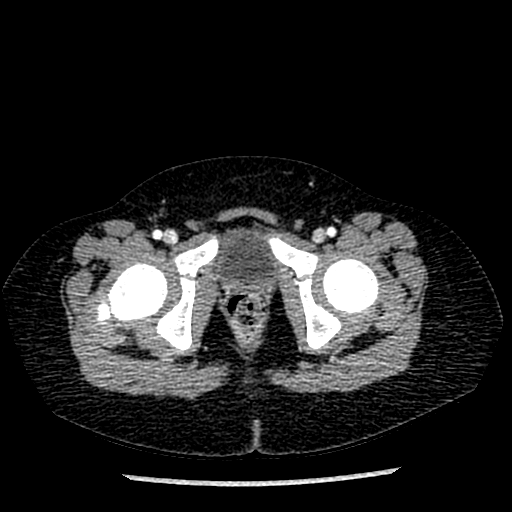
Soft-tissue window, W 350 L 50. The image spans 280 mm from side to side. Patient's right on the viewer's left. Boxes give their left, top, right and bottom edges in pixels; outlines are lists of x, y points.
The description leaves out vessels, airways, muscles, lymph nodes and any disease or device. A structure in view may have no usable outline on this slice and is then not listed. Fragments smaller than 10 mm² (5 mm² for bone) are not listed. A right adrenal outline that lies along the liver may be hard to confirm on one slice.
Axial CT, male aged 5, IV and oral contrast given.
Anatomy:
[{"structure": "right proximal femur", "location": ["outline (135, 265) (147, 265) (162, 274) (167, 290) (163, 303) (155, 312) (147, 316) (121, 320) (112, 315) (99, 319) (98, 310) (100, 304) (107, 298) (120, 275) (129, 267)"]},
{"structure": "urinary bladder", "location": ["outline (238, 229) (253, 230) (263, 238) (277, 270) (277, 275) (271, 283) (254, 287) (234, 286) (225, 284) (218, 278) (216, 264) (224, 239) (230, 232)"]},
{"structure": "rectum", "location": ["outline (244, 289) (257, 293) (265, 302) (266, 307) (263, 323) (257, 334) (249, 341) (244, 340) (235, 332) (228, 321) (225, 312) (225, 305) (229, 296) (238, 290)"]},
{"structure": "left proximal femur", "location": ["outline (343, 260) (356, 260) (362, 263) (370, 269) (375, 277) (377, 284) (375, 299) (363, 310) (351, 312) (338, 309) (330, 302) (325, 293) (324, 276) (327, 270) (336, 262)"]},
{"structure": "other bones", "location": ["outline (182, 278) (192, 280) (195, 288) (190, 324) (191, 343) (190, 346) (184, 350) (172, 345) (156, 330) (158, 321) (180, 301) (182, 295) (182, 286) (180, 281)", "outline (211, 239) (214, 239) (217, 244) (215, 255) (207, 263) (200, 266) (197, 269) (194, 276) (191, 276) (189, 273) (180, 273) (176, 265) (176, 257) (189, 250) (199, 247)", "outline (276, 238) (298, 250) (316, 256) (317, 261) (313, 272) (310, 274) (303, 274) (299, 277) (290, 266) (281, 262) (276, 257) (272, 249) (272, 241)", "outline (310, 276) (310, 289) (314, 303) (318, 306) (321, 306) (340, 323) (340, 328) (337, 332) (318, 348) (310, 347) (306, 340) (307, 326) (299, 291) (300, 286) (295, 282) (301, 282)"]},
{"structure": "skin surface", "location": ["outline (240, 155) (290, 158) (319, 166) (375, 196) (434, 216) (461, 238) (487, 275) (501, 312) (495, 344) (479, 379) (469, 392) (393, 431) (344, 449) (312, 455) (273, 457) (250, 454) (224, 459) (177, 456) (119, 443) (66, 421) (49, 406) (22, 359) (1, 296) (2, 285) (21, 255) (53, 226) (112, 204) (158, 172) (196, 160)"]}]